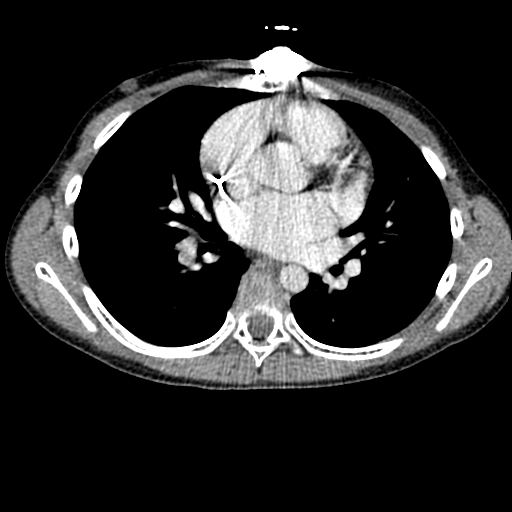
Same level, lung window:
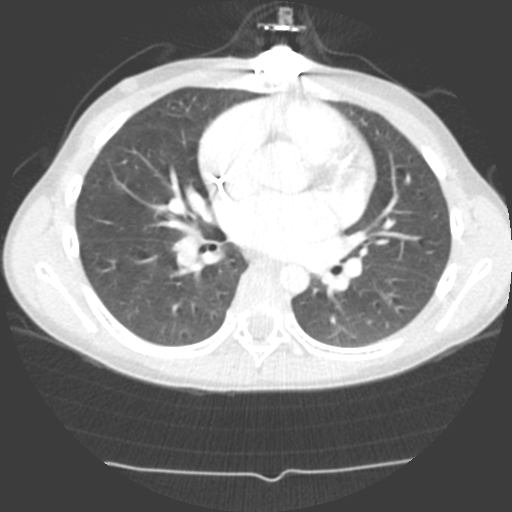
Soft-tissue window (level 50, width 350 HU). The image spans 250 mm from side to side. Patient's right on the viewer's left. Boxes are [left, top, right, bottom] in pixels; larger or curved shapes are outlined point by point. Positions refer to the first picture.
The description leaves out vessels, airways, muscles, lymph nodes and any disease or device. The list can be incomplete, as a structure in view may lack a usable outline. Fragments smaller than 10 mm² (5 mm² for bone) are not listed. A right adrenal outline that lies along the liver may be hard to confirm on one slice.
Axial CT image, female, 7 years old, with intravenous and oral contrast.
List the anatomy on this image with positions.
[{"structure": "spinal canal", "location": ["[249, 314, 273, 337]"]},
{"structure": "right lung", "location": ["outline 184,85 238,88 262,95 227,110 204,132 200,140 199,164 210,191 210,207 196,193 189,195 192,207 205,220 217,223 227,237 243,250 249,265 241,276 223,323 212,335 188,345 164,346 145,341 128,330 108,311 87,282 78,258 73,209 84,173 99,149 135,111 with a hole 175,198 184,205 180,213 168,207 with a hole 192,233 198,237 198,254 210,252 216,257 213,262 203,263 198,270 190,270 177,257 176,245"]},
{"structure": "left lung", "location": ["outline 330,101 347,101 378,112 404,134 437,177 449,210 451,251 430,300 398,331 358,347 330,345 311,337 298,324 290,305 292,298 307,287 312,275 332,292 345,289 350,279 362,270 360,259 351,257 341,264 338,274 331,271 365,239 361,231 350,235 343,231 364,211 375,180 374,166 364,142 330,106"]},
{"structure": "heart", "location": ["outline 284,94 321,102 333,109 363,143 372,178 361,212 332,244 289,257 246,247 218,226 201,158 206,134 217,119 242,104"]},
{"structure": "esophagus", "location": ["[250, 252, 276, 270]"]},
{"structure": "bones", "location": ["outline 39,262 46,263 52,269 62,286 76,305 95,326 94,331 90,331 84,325 70,303 56,287 37,275 35,267", "[62, 226, 78, 256]", "[65, 176, 81, 203]", "outline 84,288 88,288 95,295 120,325 136,338 151,346 176,348 202,342 222,327 228,312 235,319 246,315 244,319 251,338 249,344 258,347 269,346 267,338 274,327 274,318 269,314 271,309 281,314 283,330 289,336 291,344 283,341 278,342 258,366 243,342 234,337 238,328 236,320 233,330 221,345 218,344 211,351 202,355 189,358 164,358 144,354 120,342 104,327 87,302", "outline 125,112 128,115 117,129 102,144 96,148 94,146 94,142 98,134 111,121", "[242, 70, 289, 91]", "outline 289,314 292,315 297,325 306,335 313,340 328,346 337,348 364,348 393,340 400,340 400,342 386,354 362,360 340,360 325,358 323,356 314,356 287,328 285,319", "[422, 148, 445, 178]", "outline 484,258 488,258 491,261 491,267 489,271 469,287 452,312 448,322 443,328 438,330 436,326 445,317 448,310 466,284 475,266", "[437, 264, 456, 297]", "[450, 209, 463, 237]"]},
{"structure": "skin surface", "location": ["outline 274,48 286,48 316,64 392,84 417,99 441,122 510,213 510,298 500,311 472,336 401,371 356,383 304,389 217,390 158,383 110,367 50,334 28,314 14,295 1,266 1,251 22,204 53,163 82,116 111,89 145,72 189,60 247,59"]}]